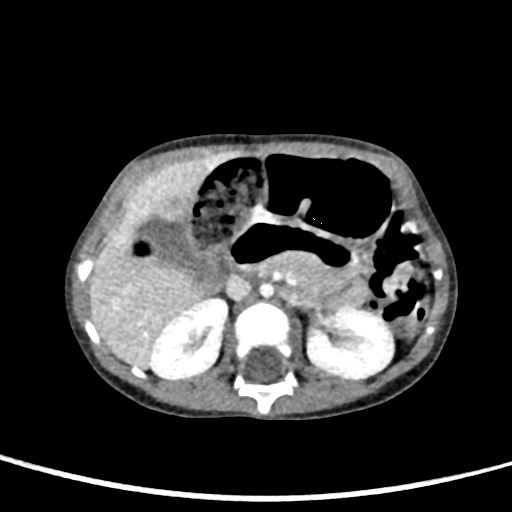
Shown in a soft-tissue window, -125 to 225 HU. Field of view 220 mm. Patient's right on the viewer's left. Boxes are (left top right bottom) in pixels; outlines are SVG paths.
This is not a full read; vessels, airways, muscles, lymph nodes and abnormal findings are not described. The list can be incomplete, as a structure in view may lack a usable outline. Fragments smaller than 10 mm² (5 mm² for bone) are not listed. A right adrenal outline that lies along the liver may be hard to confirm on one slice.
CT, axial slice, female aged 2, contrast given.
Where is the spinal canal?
At (245 348 283 382).
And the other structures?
- Liver: outline M239 151L245 153L219 163L205 176L184 218L170 219L151 213L135 226L129 248L131 256L139 262L183 272L193 282L200 297L162 326L151 348L146 369L118 359L96 329L90 285L98 256L128 198L142 180L160 170L201 157Z; 23.6 cm²
- Large intestine: outline M249 156L261 160L262 201L253 209L250 220L227 244V254L234 267L221 291L204 299L201 290L185 271L149 263L132 254V244L140 239L151 244L175 265L197 270L200 260L187 228L197 192L219 165Z; outline M401 203L421 233L435 282V294L425 326L418 335L407 340L397 338L377 314L364 306L368 291L370 244Z; 25.6 cm²
- Gallbladder: outline M150 216H158L183 226L198 260V266L196 268H188L177 264L152 242L138 237L135 234L136 227Z; 3.4 cm²
- Right kidney: outline M211 299H220L227 304L221 344L213 364L199 374L184 378H165L158 375L152 369L150 361L161 331L187 310Z; 7.9 cm²
- Duodenum: outline M257 221L297 226L338 242L355 253L359 260V269L345 288L327 293L331 271L318 255L309 251L288 250L254 264L239 265L230 256L228 246L248 225Z; 7.8 cm²
- Stomach: outline M274 152L320 159L357 158L371 163L384 174L393 190V208L386 222L371 236L366 251H358L332 235L297 221L270 214L263 195V160Z; 17.1 cm²
- Pancreas: outline M294 251L314 255L328 271V280L321 292L313 295L308 294L302 289L292 272L282 268L276 269L267 266L269 260L281 254Z; outline M357 274H360L363 277L366 284L364 298L361 305H344L331 311L328 310L324 304V300L330 295L344 291Z; 4.4 cm²
- Left kidney: outline M342 308H356L375 315L393 337L394 352L391 360L373 375L361 379L340 377L318 367L308 358V331L317 328L327 332L334 324V314Z; 8.6 cm²
- Bones: (78 260 92 280); (86 322 98 342); (134 368 142 375); outline M289 373H291L296 382V384L292 386V392L290 394H283L278 396L271 403L269 409L265 413H262L258 409V402L253 397L248 395H240L239 388L235 387V382L238 376L241 377L245 384L269 386L284 381Z; (236 303 290 356)
- Skin surface: outline M215 133L341 136L380 146L408 166L445 234L457 278L456 307L447 338L433 364L414 384L381 404L331 417L295 421L187 418L154 411L136 403L95 371L74 336L64 302L66 265L80 231L112 180L138 154L170 140Z